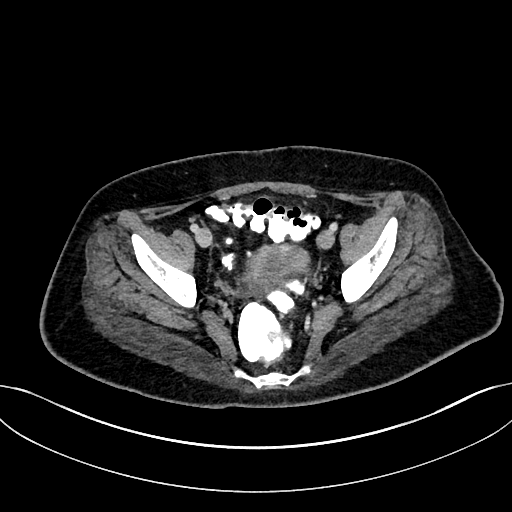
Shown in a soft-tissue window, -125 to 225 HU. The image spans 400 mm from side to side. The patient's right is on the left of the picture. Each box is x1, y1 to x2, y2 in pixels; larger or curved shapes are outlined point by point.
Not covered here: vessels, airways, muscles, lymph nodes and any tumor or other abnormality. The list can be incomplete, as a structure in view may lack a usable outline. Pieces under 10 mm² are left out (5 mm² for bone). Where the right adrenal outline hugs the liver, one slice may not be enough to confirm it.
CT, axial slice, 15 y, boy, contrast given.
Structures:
| Organ or tissue | Where |
|---|---|
| Large bowel | outline [262, 195, 278, 204, 299, 205, 313, 211, 321, 219, 320, 226, 302, 240, 286, 239, 275, 242, 266, 235, 237, 227, 229, 222, 214, 221, 204, 212, 208, 206, 214, 204, 228, 201, 252, 202]; outline [225, 236, 230, 236, 234, 241, 234, 252, 241, 253, 245, 250, 251, 251, 251, 253, 246, 259, 241, 260, 231, 269, 227, 269, 220, 261, 220, 257, 226, 250, 223, 244, 223, 239]; outline [293, 278, 302, 280, 305, 289, 301, 297, 279, 320, 280, 325, 291, 337, 290, 349, 283, 358, 267, 365, 256, 360, 247, 360, 238, 344, 238, 325, 242, 310, 247, 304, 280, 283] |
| Bladder | outline [273, 244, 291, 244, 302, 247, 311, 258, 310, 268, 305, 273, 282, 280, 256, 297, 243, 297, 239, 294, 237, 288, 240, 273, 256, 250] |
| Bone | outline [133, 234, 137, 234, 161, 260, 189, 274, 194, 279, 196, 298, 195, 303, 191, 307, 186, 307, 178, 303, 143, 270, 138, 263, 134, 251, 131, 239]; outline [304, 367, 307, 367, 309, 371, 302, 372, 287, 385, 282, 383, 274, 383, 271, 385, 268, 384, 257, 387, 249, 379, 241, 375, 237, 376, 235, 374, 236, 371, 240, 371, 247, 376, 257, 378, 259, 376, 264, 376, 274, 372, 286, 376, 291, 376, 300, 371, 302, 372]; outline [393, 217, 397, 221, 396, 238, 393, 251, 387, 263, 362, 295, 354, 301, 346, 301, 341, 289, 342, 274, 375, 245, 384, 227] |
| Body surface (skin) | outline [283, 146, 319, 146, 395, 158, 428, 174, 499, 284, 503, 311, 494, 331, 429, 367, 380, 389, 315, 405, 264, 409, 202, 409, 149, 399, 95, 381, 63, 364, 48, 350, 39, 326, 44, 295, 78, 215, 99, 189, 126, 174, 172, 160] |